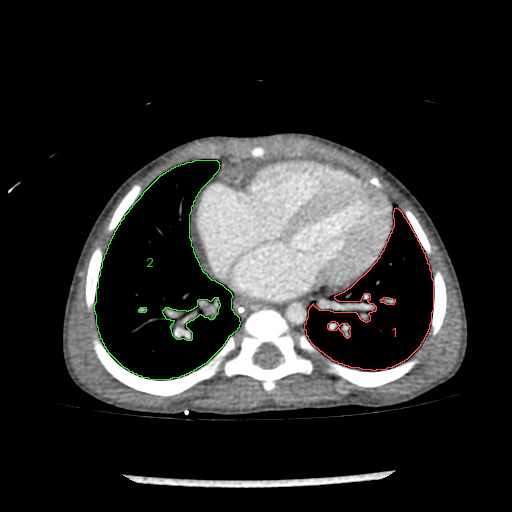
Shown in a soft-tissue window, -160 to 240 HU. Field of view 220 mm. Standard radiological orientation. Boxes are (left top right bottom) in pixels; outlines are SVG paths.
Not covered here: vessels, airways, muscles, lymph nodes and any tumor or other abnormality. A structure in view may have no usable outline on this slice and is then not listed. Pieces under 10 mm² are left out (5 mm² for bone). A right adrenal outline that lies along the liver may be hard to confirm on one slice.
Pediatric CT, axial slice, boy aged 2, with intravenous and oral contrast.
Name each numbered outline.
1: left lung
2: right lung
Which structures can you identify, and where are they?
- Right lung: outline M194 160H217L220 165L191 207V245L202 270L231 292V308L239 317L240 324L223 346L193 371L170 379H149L123 367L104 346L94 311L98 277L114 231L132 205L160 175Z with a hole M215 297L220 305L212 319L199 314L186 323L192 333L190 340L177 339L172 334L170 326L174 321L167 319L162 312L166 307L188 311L197 306L199 299L211 301Z
- Heart: outline M278 161H323L345 168L367 180L387 200L392 223L383 246L372 263L343 289L323 297L294 302L256 301L218 281L204 266L195 246L192 224L195 205L201 194L219 176Z
- Esophagus: (234 300 248 315)
- Spinal canal: (255 343 280 369)
- Left lung: outline M396 207L417 237L431 271L433 310L429 329L420 346L407 359L392 367L376 370L350 367L332 360L310 342L304 329L308 309L313 303L320 310L356 312L362 320L370 319L368 313L376 307L367 301L370 298L368 293L360 301H338L334 296L349 288L380 256L394 225L393 211Z
- Bones: (86 250 101 305); outline M231 338L234 346L219 358V362L214 372L209 377L197 381L178 393L165 396L138 390L119 380L105 367L95 349L96 343H98L119 366L135 376L151 381H169L186 377L207 366L221 352Z; outline M136 186L139 187L138 193L123 213L116 225L110 229L109 227L112 218L119 205Z; outline M263 310H271L285 321L287 328L279 336L290 337L296 357L311 364V370L308 373L303 371L289 373L275 379L273 381L274 386L268 390L264 387V380L242 373L228 375L225 370L226 364L240 354L244 338L254 337L246 329V322L253 314Z with a hole M262 341L274 342L284 355L285 361L271 370H265L254 365L251 362V356Z; (252 148 261 155); (300 337 312 349); outline M410 362H413V364L407 371L399 377L381 385L372 387L361 386L353 383L339 374L334 367V365H336L359 372H382L397 368Z; (371 178 379 185); outline M407 212H409L415 218L424 233L429 244V251L423 246L420 241L408 218Z; outline M438 273L441 276L445 287L446 307L441 325L439 329L434 333L433 315L435 305V278Z
- Skin surface: outline M284 132L319 136L370 158L390 172L423 209L447 253L465 310V351L455 372L434 389L385 407L346 404L307 411L249 415H210L190 409L157 413L115 407L89 395L68 370L62 332L68 294L78 261L106 205L137 172L181 146L218 136L248 137Z